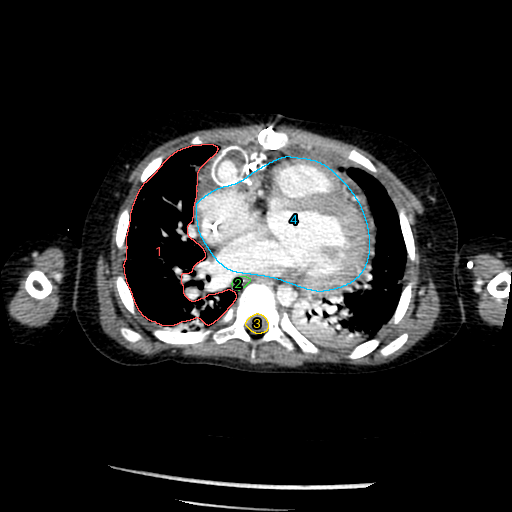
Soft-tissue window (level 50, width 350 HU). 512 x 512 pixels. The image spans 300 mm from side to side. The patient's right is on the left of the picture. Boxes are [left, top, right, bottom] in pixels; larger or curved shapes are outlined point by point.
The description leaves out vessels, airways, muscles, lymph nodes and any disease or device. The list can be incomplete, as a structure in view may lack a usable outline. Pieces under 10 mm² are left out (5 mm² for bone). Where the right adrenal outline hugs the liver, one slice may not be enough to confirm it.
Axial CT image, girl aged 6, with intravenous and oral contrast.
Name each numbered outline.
1: right lung
2: esophagus
3: spinal canal
4: heart
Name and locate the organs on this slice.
Right lung: outline 201,144 213,144 218,149 197,173 193,217 187,233 203,248 205,257 191,272 181,275 183,292 194,301 230,289 236,298 209,325 197,317 174,325 161,325 141,314 126,282 123,264 130,212 143,183 170,155 182,148. Heart: outline 285,156 324,164 348,186 361,206 368,228 369,254 362,272 346,285 316,291 273,277 232,271 216,260 200,236 196,203 201,198. The esophagus is at [231, 276, 250, 290]. The spinal canal is at outline 256,313 263,315 268,322 268,328 264,332 255,333 245,325 246,320. Left lung: outline 350,168 371,174 383,185 395,206 406,251 397,305 387,322 370,336 361,336 344,325 349,316 345,299 349,294 368,287 372,279 375,253 374,221 366,197 348,174. Skeleton at outline 33,271 40,271 46,277 52,287 51,291 43,298 36,298 32,296 25,288 25,282 28,276; outline 125,211 128,215 128,223 122,244 119,246 116,242 116,232 120,216; outline 120,277 124,281 131,295 133,302 132,312 125,306 119,295 117,289 117,280; [122, 328, 139, 341]; [141, 158, 161, 181]; outline 167,329 170,331 177,330 185,335 194,335 199,332 207,333 201,341 188,344 174,344 168,343 160,339 155,334 159,330 163,331; outline 251,284 263,284 272,292 275,301 275,310 279,317 277,326 282,333 279,337 291,345 290,349 276,339 265,340 263,338 267,333 269,326 268,320 259,313 254,313 248,317 243,324 243,328 249,337 248,341 237,337 229,339 224,343 218,343 214,338 219,330 227,328 234,323 241,295; [224, 309, 232, 320]; [266, 133, 287, 148]; outline 284,316 290,321 292,325 303,336 304,339 312,347 316,349 315,352 305,351 294,338 283,329 281,325 281,320; [350, 340, 377, 358]; [382, 334, 407, 355]; outline 408,286 410,286 411,291 410,300 405,313 401,319 396,323 394,321 395,313 402,293; outline 401,213 403,213 407,219 411,230 414,245 413,259 409,255 404,240 400,224; outline 502,272 506,272 509,275 509,291 505,297 497,298 488,291 487,286 492,279. The outer skin contour is at outline 194,108 238,113 269,112 303,120 344,124 386,134 410,146 433,171 457,227 465,236 502,236 511,241 510,302 497,334 485,341 460,333 434,351 408,363 352,375 256,373 170,361 126,365 103,355 75,325 70,325 45,345 27,345 19,341 1,299 1,265 21,244 35,236 50,232 76,234 82,228 110,165 126,141 141,126 159,116.